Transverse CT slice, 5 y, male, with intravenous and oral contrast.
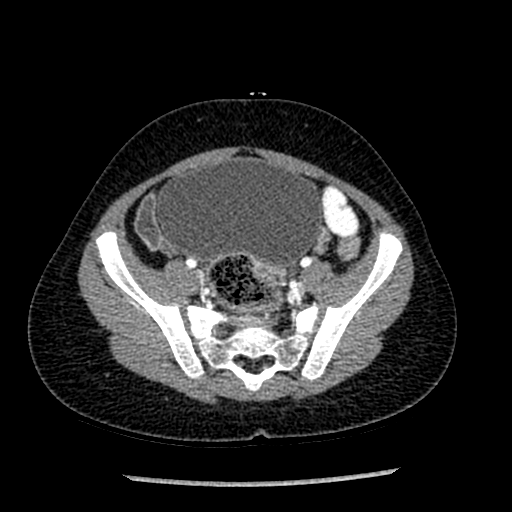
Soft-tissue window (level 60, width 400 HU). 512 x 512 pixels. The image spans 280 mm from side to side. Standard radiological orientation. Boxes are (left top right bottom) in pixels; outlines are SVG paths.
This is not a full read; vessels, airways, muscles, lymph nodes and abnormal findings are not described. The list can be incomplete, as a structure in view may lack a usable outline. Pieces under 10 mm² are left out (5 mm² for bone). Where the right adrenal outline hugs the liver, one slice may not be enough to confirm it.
On this slice:
| Label | Position |
|---|---|
| Small intestine | outline M153 190H155V223L163 241L176 253V255L173 257H168L159 251L149 249L137 234L134 228L136 215L140 203L143 198Z; (323 186 358 236) |
| Large intestine | outline M236 254H243L260 264L280 271V298L276 307L271 311L263 313L237 311L224 306L215 298L206 269L214 260Z; (313 228 331 254); (337 237 359 261) |
| Urinary bladder | outline M238 157L261 159L287 168L306 179L317 191L322 212L319 230L308 250L294 263L273 265L240 251L200 260L175 248L164 237L156 215L163 186L194 168Z |
| Bones | outline M105 232H113L116 235L119 253L125 267L142 291L161 305H176L178 307L183 326L203 371L197 377H191L184 371L157 322L106 271L96 243V239Z; outline M314 305L317 308L316 318L311 332L305 331L301 334L306 338L307 344L297 363L290 369L277 370L254 390L246 387L229 368L212 366L207 361L201 349L204 345L192 334L187 314L188 306L217 313L221 319L210 330L211 336L216 340L231 338L249 327L264 329L281 340L298 333L295 317Z with a hole M239 353L249 357L273 355L275 363L259 374H251L231 360Z; outline M383 233L394 236L401 244L402 248L393 268L352 316L322 373L318 377L310 379L302 374V370L326 310L328 307H341L361 289L373 269L378 254L380 235Z |
| Skin surface | outline M251 97L293 100L333 114L365 138L390 168L421 217L453 295L457 330L447 369L434 388L409 409L377 423L311 437L223 443L175 441L123 431L73 412L44 385L29 350L28 313L44 268L102 171L141 128L187 104Z |